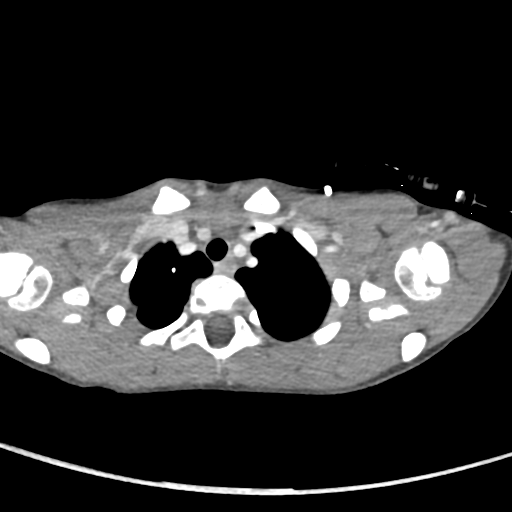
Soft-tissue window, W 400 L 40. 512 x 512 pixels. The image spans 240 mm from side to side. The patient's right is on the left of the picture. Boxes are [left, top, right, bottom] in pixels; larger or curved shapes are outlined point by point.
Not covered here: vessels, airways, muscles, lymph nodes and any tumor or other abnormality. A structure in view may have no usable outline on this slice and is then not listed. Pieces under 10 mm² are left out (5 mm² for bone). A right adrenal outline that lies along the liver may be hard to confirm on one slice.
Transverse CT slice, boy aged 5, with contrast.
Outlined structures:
Right lung: outline 167,244 173,247 180,258 196,253 202,254 211,269 206,275 197,275 191,280 187,298 181,305 179,314 172,321 160,327 152,327 138,316 140,305 132,298 132,282 138,265 144,257 157,246
Spinal canal: [205, 314, 234, 343]
Esophagus: [215, 260, 234, 274]
Left lung: outline 281,232 290,236 311,258 327,288 327,305 319,322 307,333 291,339 277,337 265,328 257,308 238,279 240,270 252,270 260,263 252,251 252,245 257,240
Skeleton: [0, 252, 51, 310]; [16, 338, 49, 363]; [63, 287, 88, 305]; [63, 314, 80, 322]; [107, 305, 125, 325]; [120, 255, 136, 282]; outline 184,313 186,315 186,319 183,324 174,330 162,344 152,343 149,345 144,345 141,343 141,340 144,336 155,330 165,328 176,321; [152, 186, 189, 214]; outline 236,316 242,317 251,332 259,339 256,344 252,346 244,346 223,359 216,358 213,354 194,342 188,343 177,349 172,348 171,338 196,320 201,321 207,344 211,348 219,349 225,347 229,344 235,334 234,318; [190, 275, 244, 313]; [244, 187, 279, 214]; [249, 310, 259, 325]; [293, 227, 317, 255]; [313, 322, 340, 344]; [332, 278, 349, 306]; [360, 281, 385, 301]; [369, 304, 407, 320]; [394, 241, 449, 300]; [401, 332, 425, 361]
Outer skin contour: outline 167,178 209,181 262,178 302,186 383,188 405,192 509,233 510,284 472,327 424,362 377,385 340,394 218,390 121,393 73,385 1,355 1,214 22,212 58,199 121,194